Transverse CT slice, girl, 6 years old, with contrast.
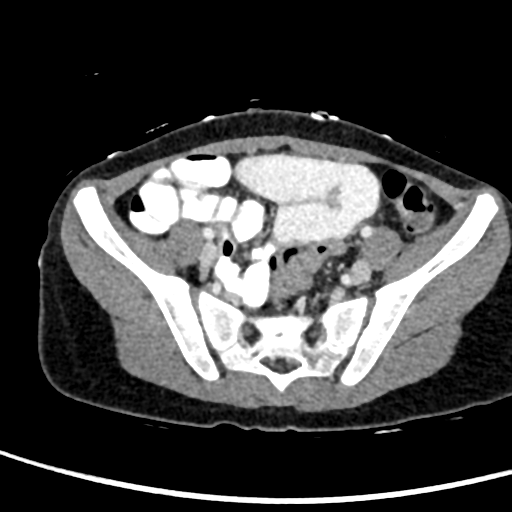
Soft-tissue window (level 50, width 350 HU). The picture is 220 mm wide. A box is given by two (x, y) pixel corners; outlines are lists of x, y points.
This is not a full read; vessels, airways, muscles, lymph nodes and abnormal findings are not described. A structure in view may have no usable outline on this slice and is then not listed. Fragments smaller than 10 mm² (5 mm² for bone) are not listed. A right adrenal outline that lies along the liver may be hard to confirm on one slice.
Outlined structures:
| Organ or tissue | Where |
|---|---|
| Small intestine | outline (191, 153) (220, 155) (232, 167) (243, 158) (264, 154) (289, 154) (358, 164) (375, 176) (379, 200) (373, 212) (344, 236) (287, 243) (277, 248) (267, 258) (268, 279) (263, 300) (250, 306) (228, 291) (214, 270) (219, 257) (215, 229) (192, 220) (164, 222) (151, 212) (140, 192) (141, 185) (152, 173) |
| Large intestine | outline (134, 192) (137, 192) (140, 195) (150, 215) (168, 226) (168, 229) (165, 232) (161, 234) (146, 233) (138, 230) (132, 224) (129, 218) (128, 210) (130, 198); outline (326, 238) (341, 240) (345, 244) (347, 251) (341, 254) (330, 255) (320, 267) (312, 273) (298, 268) (275, 274) (270, 272) (268, 266) (270, 256) (277, 253) (283, 247) (310, 244); outline (387, 167) (395, 168) (406, 174) (422, 188) (425, 196) (434, 202) (435, 219) (433, 225) (428, 230) (418, 234) (409, 234) (403, 230) (398, 208) (384, 196) (380, 188) (379, 176) |
| Rectum | outline (292, 271) (299, 271) (307, 274) (310, 277) (312, 284) (307, 289) (296, 295) (274, 304) (271, 300) (269, 289) (271, 279) (280, 274) |
| Skeleton | outline (86, 187) (95, 189) (111, 226) (140, 260) (154, 271) (178, 277) (187, 284) (190, 302) (207, 352) (217, 371) (217, 378) (206, 379) (194, 369) (184, 357) (147, 286) (89, 234) (74, 204) (77, 193); outline (202, 292) (242, 314) (236, 341) (250, 347) (263, 337) (257, 320) (292, 316) (309, 322) (300, 337) (315, 351) (327, 340) (322, 318) (331, 306) (363, 297) (367, 303) (353, 343) (332, 370) (326, 375) (296, 377) (280, 390) (266, 375) (233, 369) (223, 361) (222, 352) (212, 344) (204, 327) (198, 302) with a hole (275, 353) (295, 357) (302, 365) (288, 374) (277, 374) (259, 363) (261, 357); outline (482, 194) (489, 194) (493, 198) (497, 210) (481, 237) (468, 252) (422, 286) (364, 376) (352, 385) (343, 383) (342, 375) (370, 321) (376, 303) (376, 292) (408, 276) (433, 258) (462, 226) (477, 197) |
| Outer skin contour | outline (253, 107) (317, 110) (340, 116) (390, 136) (510, 195) (510, 399) (447, 418) (416, 421) (388, 431) (268, 432) (191, 427) (141, 419) (82, 403) (61, 393) (50, 383) (42, 370) (37, 350) (37, 266) (50, 213) (63, 188) (80, 171) (114, 152) (207, 116) |